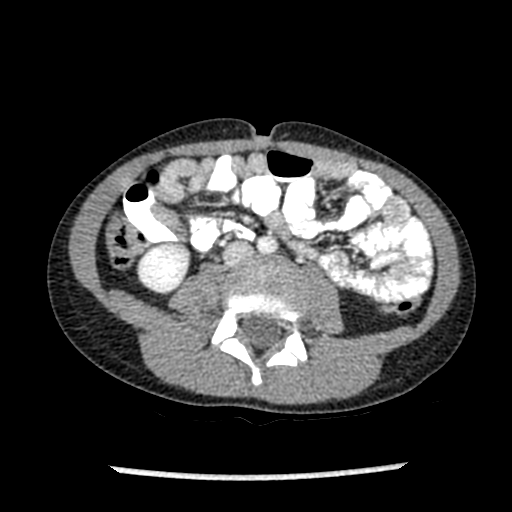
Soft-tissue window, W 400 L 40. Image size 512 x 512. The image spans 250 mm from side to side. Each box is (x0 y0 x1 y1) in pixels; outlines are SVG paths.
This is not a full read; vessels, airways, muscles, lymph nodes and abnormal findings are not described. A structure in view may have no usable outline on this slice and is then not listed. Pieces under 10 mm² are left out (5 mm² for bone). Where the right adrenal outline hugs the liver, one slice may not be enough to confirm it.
Transverse CT slice, 6 y, boy, IV and oral contrast given.
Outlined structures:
| Organ or tissue | Where |
|---|---|
| Small intestine | outline M270 149L355 166L378 176L395 189L417 214L431 239L434 265L427 289L412 299L381 301L354 289H342L315 257L277 233L259 235L253 241L235 237L212 253H202L182 241L152 240L125 212L123 197L126 189L156 164L175 158H209Z; about 68.4 cm² on this slice |
| Large intestine | (105 212 149 270); (380 300 419 314); about 5.0 cm² on this slice |
| Right kidney | (139 244 189 293); about 4.7 cm² on this slice |
| Skeleton | outline M239 296L246 298L251 296L257 298L263 297V305L271 304L267 311L264 309L258 311V307L256 309H251L248 312H236L233 315L236 330L231 337L237 339L243 345L248 353L252 365L257 368L260 374L261 382L256 385L252 381L253 369L250 365L223 351L220 348L222 344L221 341L217 344L212 343V338L219 323L226 312L232 308L229 301L233 297Z; outline M296 333L299 335L303 344L306 358L303 361L298 359L297 364L294 366L283 364H274L269 366L267 363L270 358L285 347V342L288 337Z; (281 312 297 320) |
| Outer skin contour | outline M215 118L237 119L261 129L286 122L323 126L401 164L442 199L458 221L471 251L475 299L461 343L436 372L406 393L369 407L328 414H278L195 406L158 397L105 372L70 342L54 315L47 285L50 246L66 209L84 186L130 150L174 128Z |